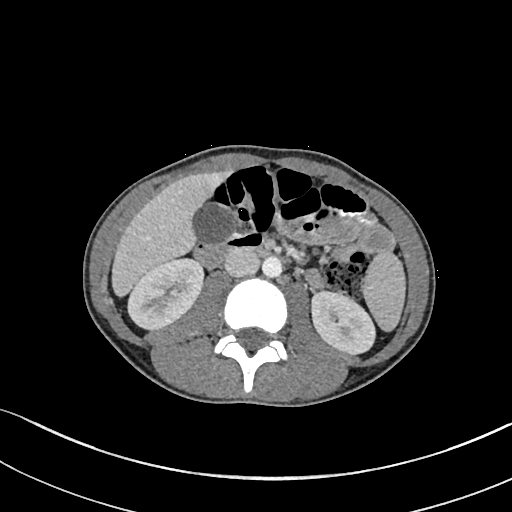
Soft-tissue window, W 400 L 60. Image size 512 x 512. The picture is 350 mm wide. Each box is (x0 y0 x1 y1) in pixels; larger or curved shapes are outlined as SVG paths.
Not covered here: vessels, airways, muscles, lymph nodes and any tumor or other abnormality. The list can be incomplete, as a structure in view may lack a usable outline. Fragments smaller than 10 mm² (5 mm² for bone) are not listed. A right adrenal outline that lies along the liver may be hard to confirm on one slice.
Axial CT, male aged 16, contrast given.
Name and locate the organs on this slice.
| Structure | Location |
|---|---|
| Liver | outline M220 171L229 173L190 214L189 229L194 239L192 247L182 255L153 266L123 295H117L112 283L113 261L120 238L132 218L174 182L190 175Z |
| Right kidney | outline M179 258H190L201 266L203 282L198 296L188 310L173 322L151 330L140 327L132 320L127 310L132 290L149 271L160 264Z |
| Gallbladder | outline M205 202H216L225 205L231 209L235 215V231L231 237L221 243L206 244L199 242L192 232V214L197 207Z |
| Duodenum | outline M252 232H259L263 234L265 238L263 250L261 253L252 249L235 248L229 252L220 265L213 269L204 267L195 259L193 255V248L197 244H223L236 236Z |
| Large bowel | outline M259 164L271 168H291L309 174L313 177V183L302 195L278 205L279 221L273 231H242L238 227L236 212L225 203L210 199V196L222 181L237 169Z; outline M357 250L365 252L369 256L370 260L362 281L361 302H358L347 295L328 289L323 279V269L327 263L334 260L345 259Z |
| Small bowel | outline M325 182L358 193L380 223L393 233L395 247L373 254L357 248L344 257L334 258L330 255V243L313 245L284 237L279 232L280 205L303 196L313 186Z; outline M306 268H316L318 270L323 286L322 289H319L314 292L310 290L304 275V270Z |
| Left kidney | outline M323 290L349 298L365 310L375 328V339L368 350L359 354H349L331 346L320 336L312 321L311 298L314 294Z |
| Spleen | outline M381 252L393 253L400 261L405 276L403 308L396 325L389 331L382 329L375 320L363 291L368 268L374 258Z |
| Bone | outline M229 335H232L235 338V341L243 348L249 358L253 357L258 350L268 346L270 342L274 340L282 344L286 353V357L284 359L280 358L275 362H264L261 364L254 372L252 387L247 392L244 389L243 372L239 363L234 358L225 356L221 352L217 353L215 351V347L218 342L222 338Z; outline M254 278L265 280L272 284L283 295L286 305V318L283 325L273 333L256 325L234 329L225 319L224 308L231 291L241 282Z |
| Body surface (skin) | outline M238 144L310 150L336 158L391 193L421 229L435 272V293L429 320L410 351L368 384L333 399L298 407L197 401L173 393L142 374L117 351L92 319L82 284L84 255L90 234L108 206L125 189L156 170L209 148Z |